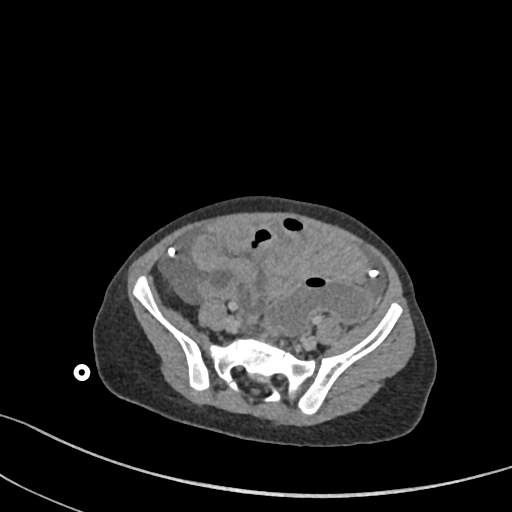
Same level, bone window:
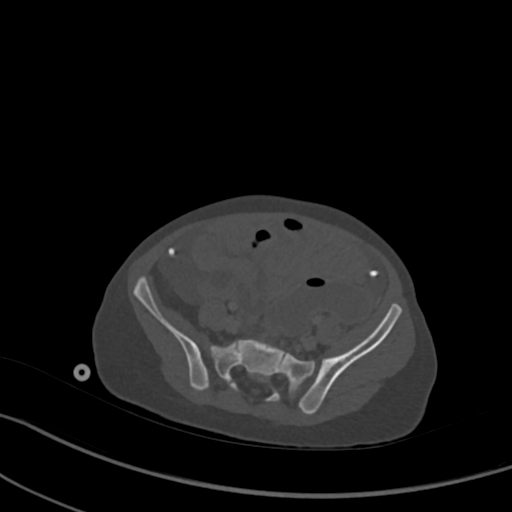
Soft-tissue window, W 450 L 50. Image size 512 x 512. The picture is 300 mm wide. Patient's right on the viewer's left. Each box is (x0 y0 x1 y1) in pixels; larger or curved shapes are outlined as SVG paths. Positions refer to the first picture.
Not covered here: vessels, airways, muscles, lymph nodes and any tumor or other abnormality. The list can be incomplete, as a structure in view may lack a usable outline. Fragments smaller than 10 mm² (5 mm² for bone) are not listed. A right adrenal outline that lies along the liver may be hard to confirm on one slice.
Axial CT, male aged 3, with contrast.
Structures:
The small intestine is at outline M284 215L294 216L319 230L346 238L372 251L387 275L380 303L374 306L373 295L364 285L313 273L269 301L257 323L247 324L238 316L239 302L235 299L206 297L194 305L186 303L157 267L162 253L173 242L206 222L232 219L262 223Z. Large intestine: outline M313 275L328 276L366 289L371 297V309L368 315L359 322L344 324L324 311H316L309 318L307 328L295 337H277L269 334L264 324L266 307Z. Bones: outline M141 277L145 278L153 300L162 317L197 345L201 359L207 371L208 385L204 389H196L190 384L188 362L180 342L134 294V287L138 279Z; outline M239 340H256L282 350L298 360L312 361L314 363L313 372L292 390L287 376L283 373H273L267 381L258 382L248 376L249 372L243 365L238 364L232 366L229 370L231 379L235 384V387H232L217 371L210 349L212 346L226 347Z; (268 392 279 401); outline M393 304L398 305L401 312L387 335L372 350L352 362L334 380L314 412L305 413L300 408L299 402L314 382L322 361L325 358L342 354L364 340L377 327Z. Skin surface at outline M255 195L321 204L346 213L379 236L405 267L431 336L436 366L424 411L416 425L404 435L388 441L336 449H308L248 441L171 421L118 397L103 383L93 353L94 322L111 280L131 253L154 232L189 212L223 200Z.